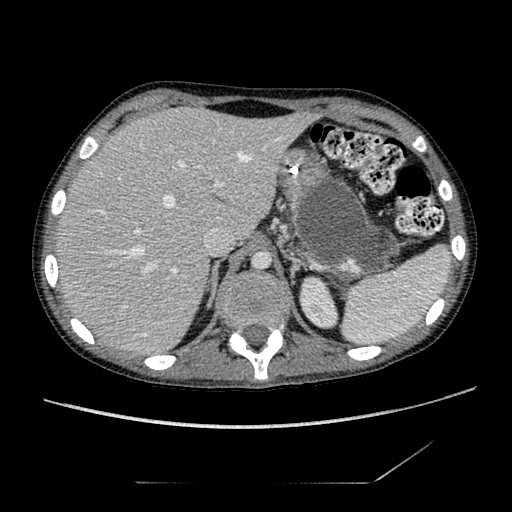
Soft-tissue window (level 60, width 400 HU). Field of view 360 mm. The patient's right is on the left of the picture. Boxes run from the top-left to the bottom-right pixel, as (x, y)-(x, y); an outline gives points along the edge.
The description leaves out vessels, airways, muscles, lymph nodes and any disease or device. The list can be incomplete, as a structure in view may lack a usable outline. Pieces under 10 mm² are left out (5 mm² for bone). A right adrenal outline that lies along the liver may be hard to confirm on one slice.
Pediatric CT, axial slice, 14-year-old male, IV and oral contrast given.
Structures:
- Liver: outline (175, 107) (200, 107) (250, 119) (282, 117) (299, 111) (318, 113) (319, 117) (281, 154) (272, 203) (251, 234) (225, 255) (209, 259) (205, 285) (180, 339) (161, 353) (132, 354) (104, 342) (70, 309) (61, 287) (57, 233) (69, 190) (93, 154) (129, 124); 194.7 cm²
- Right adrenal gland: outline (222, 257) (225, 258) (218, 264) (218, 281) (216, 291) (212, 304) (208, 309) (207, 303) (210, 298) (211, 292) (206, 290) (206, 285) (213, 266) (216, 261); 1.9 cm²
- Spinal canal: (244, 324)-(268, 344)
- Stomach: (278, 149)-(328, 198); 8.0 cm²
- Left adrenal gland: outline (281, 248) (283, 248) (291, 256) (302, 260) (310, 266) (310, 270) (301, 266) (295, 272) (293, 285) (291, 284) (289, 275) (289, 269) (292, 262) (283, 256) (280, 250); 1.7 cm²
- Pancreas: outline (328, 179) (339, 182) (357, 198) (370, 226) (389, 232) (398, 241) (400, 247) (390, 267) (349, 281) (322, 267) (303, 246) (294, 230) (296, 202) (307, 188); 33.9 cm²
- Left kidney: (299, 276)-(339, 329); 7.6 cm²
- Large intestine: outline (317, 122) (339, 124) (401, 142) (408, 150) (405, 159) (420, 166) (431, 178) (435, 198) (444, 212) (441, 230) (428, 239) (400, 233) (395, 226) (394, 191) (374, 195) (370, 187) (360, 180) (357, 171) (346, 168) (339, 159) (329, 158) (318, 144) (311, 142) (308, 132); 34.7 cm²
- Spleen: outline (440, 243) (445, 245) (450, 255) (449, 272) (439, 293) (419, 319) (404, 332) (387, 339) (370, 343) (355, 343) (346, 339) (341, 325) (350, 288) (364, 279) (390, 272); 31.7 cm²
- Bones: (44, 255)-(58, 285); (52, 190)-(65, 214); outline (73, 318) (78, 320) (90, 332) (93, 338) (93, 343) (85, 341) (74, 331) (71, 325) (71, 320); (80, 137)-(97, 158); (145, 355)-(175, 370); outline (275, 329) (279, 330) (282, 337) (282, 343) (268, 362) (266, 368) (267, 377) (264, 379) (259, 379) (255, 377) (255, 371) (252, 363) (245, 356) (235, 351) (230, 345) (229, 340) (232, 334) (237, 333) (246, 342) (245, 347) (252, 352) (258, 354) (267, 346) (267, 340) (272, 331); (348, 345)-(380, 360); (413, 136)-(425, 151); outline (438, 299) (443, 300) (443, 308) (440, 314) (430, 324) (427, 324) (426, 315) (433, 303); (438, 180)-(451, 200); (451, 236)-(465, 259)
- Skin surface: outline (160, 80) (246, 88) (348, 88) (378, 96) (417, 121) (457, 173) (471, 206) (477, 236) (477, 255) (469, 288) (459, 310) (440, 337) (423, 351) (370, 375) (316, 386) (308, 383) (263, 391) (159, 387) (128, 379) (76, 354) (53, 327) (34, 284) (32, 240) (38, 208) (58, 165) (90, 122) (124, 92)